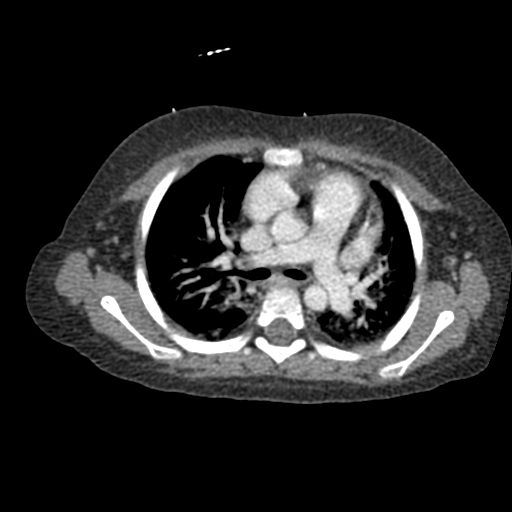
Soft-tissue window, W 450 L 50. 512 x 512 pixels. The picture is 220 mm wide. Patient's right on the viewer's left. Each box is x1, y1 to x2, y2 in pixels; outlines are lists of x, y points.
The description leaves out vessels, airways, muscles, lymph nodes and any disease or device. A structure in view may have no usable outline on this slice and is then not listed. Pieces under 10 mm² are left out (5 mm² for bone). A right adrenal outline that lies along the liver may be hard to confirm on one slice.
Transverse CT slice, female under 2 years old, IV contrast given.
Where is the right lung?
Outline [216, 155, 256, 162, 260, 169, 245, 191, 237, 222, 228, 232, 220, 232, 219, 239, 224, 248, 211, 263, 222, 274, 220, 305, 223, 308, 238, 307, 246, 318, 226, 335, 209, 338, 187, 330, 163, 310, 150, 284, 145, 249, 156, 211, 171, 185, 199, 163]; area 23.8 cm².
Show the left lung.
Outline [377, 185, 389, 191, 399, 206, 411, 243, 415, 278, 403, 313, 387, 331, 367, 341, 338, 342, 321, 330, 317, 320, 326, 311, 349, 318, 358, 308, 371, 303, 369, 288, 381, 270, 377, 247, 383, 221, 374, 192, 374, 186]; area 10.9 cm².
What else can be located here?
- Heart: outline [294, 166, 348, 170, 360, 175, 373, 190, 381, 209, 382, 234, 374, 254, 359, 268, 337, 272, 299, 261, 263, 257, 241, 243, 242, 205, 254, 176, 266, 168]; area 23.3 cm²
- Esophagus: x1=259 y1=276 x2=301 y2=289
- Vertebral canal: x1=266 y1=319 x2=293 y2=345
- Bone: outline [104, 296, 111, 296, 116, 301, 123, 316, 141, 336, 157, 346, 176, 350, 179, 352, 179, 356, 154, 356, 144, 343, 115, 316, 102, 306, 101, 300]; outline [139, 268, 142, 270, 149, 290, 161, 312, 166, 328, 160, 325, 153, 318, 142, 300, 137, 285, 137, 271]; outline [173, 171, 175, 171, 175, 174, 162, 195, 155, 209, 147, 231, 143, 236, 141, 222, 146, 204, 157, 185, 170, 172]; outline [173, 334, 177, 334, 193, 340, 200, 340, 206, 342, 218, 342, 237, 338, 240, 336, 243, 339, 247, 339, 244, 344, 236, 351, 208, 354, 190, 351, 186, 349, 172, 337]; outline [259, 337, 263, 338, 270, 345, 273, 346, 288, 347, 294, 341, 300, 339, 303, 340, 304, 345, 296, 352, 286, 357, 280, 362, 277, 362, 256, 344, 256, 339]; x1=258 y1=287 x2=303 y2=328; x1=266 y1=149 x2=300 y2=165; x1=316 y1=344 x2=360 y2=360; outline [417, 296, 419, 296, 418, 308, 410, 326, 395, 344, 386, 350, 382, 350, 380, 348, 388, 334, 402, 318]; outline [445, 310, 448, 310, 453, 313, 454, 317, 452, 321, 432, 339, 407, 366, 402, 374, 390, 378, 382, 375, 380, 372, 383, 368, 407, 359, 423, 344, 432, 332, 438, 316, 441, 312]; outline [395, 187, 399, 189, 405, 196, 417, 218, 422, 238, 422, 257, 419, 264, 414, 253, 414, 248, 408, 225, 400, 202, 396, 195]
- Body surface (skin): outline [198, 105, 234, 106, 290, 115, 374, 114, 401, 122, 434, 143, 510, 228, 511, 272, 507, 299, 510, 304, 485, 364, 468, 377, 388, 399, 319, 404, 248, 401, 161, 391, 121, 379, 45, 333, 33, 319, 26, 300, 28, 276, 39, 252, 61, 228, 103, 162, 127, 136, 160, 115]